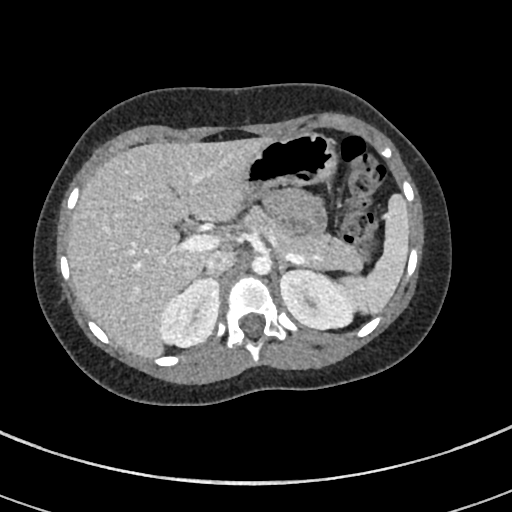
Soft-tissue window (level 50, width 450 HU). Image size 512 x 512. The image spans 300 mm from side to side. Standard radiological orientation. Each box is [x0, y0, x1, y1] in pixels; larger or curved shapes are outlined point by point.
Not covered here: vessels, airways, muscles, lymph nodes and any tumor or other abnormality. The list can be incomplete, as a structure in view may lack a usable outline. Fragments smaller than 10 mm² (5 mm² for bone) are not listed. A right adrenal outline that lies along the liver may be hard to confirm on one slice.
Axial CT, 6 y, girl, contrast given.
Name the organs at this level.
Liver, right kidney, right adrenal gland, spinal canal, pancreas, stomach, small intestine, left adrenal gland, left kidney, spleen and large intestine.
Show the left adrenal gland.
Outline 276,254 284,261 302,267 288,266 285,271 280,274 279,265 275,257.
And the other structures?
Liver: outline 264,137 274,139 252,154 241,170 240,186 245,204 236,216 214,223 191,214 174,225 179,234 177,245 182,251 213,250 197,274 168,298 157,316 163,353 153,358 130,353 92,318 80,301 72,279 68,254 70,225 90,176 114,156 137,146; 84.3 cm²
Right kidney: outline 200,278 212,278 218,285 219,307 213,330 207,338 188,347 166,345 162,340 159,325 165,306 176,294; 10.8 cm²
Right adrenal gland: [197, 271, 219, 280]
Spinal canal: [239, 313, 264, 337]
Pancreas: outline 255,205 261,207 277,230 292,241 304,242 322,234 329,234 339,239 361,260 362,269 358,273 352,273 344,269 318,270 303,265 306,260 297,253 280,254 276,252 274,248 278,242 274,235 264,236 260,233 251,233 241,222 242,216; 9.9 cm²
Stomach: outline 307,132 319,133 332,143 335,163 331,174 317,183 271,187 255,201 247,203 242,182 248,162 275,140; 14.6 cm²
Small intestine: outline 281,187 297,188 322,197 327,216 326,226 322,232 308,239 296,240 287,236 278,228 265,209 261,198 269,190; 9.1 cm²
Left kidney: outline 294,269 320,272 330,276 346,289 354,306 352,321 343,327 331,329 316,329 298,321 286,307 280,290 282,277; 11.9 cm²
Spleen: outline 394,193 401,194 406,204 408,247 405,268 385,306 374,315 361,314 356,309 352,295 337,278 350,274 365,277 374,268 384,252 387,203; 12.6 cm²
Large intestine: outline 351,134 362,136 368,144 367,150 387,168 385,179 371,196 380,223 377,232 380,244 374,259 369,264 337,235 346,200 352,194 347,184 351,166 340,158 339,145 344,137; 14.1 cm²
Bones: [60, 257, 69, 278]; [68, 188, 78, 208]; [89, 322, 108, 342]; [155, 356, 177, 366]; [218, 323, 224, 335]; outline 249,278 257,279 267,288 277,315 283,312 296,328 292,330 282,326 285,333 283,339 275,335 266,335 264,333 266,324 264,315 250,311 241,316 237,321 243,333 241,342 236,342 229,347 228,340 230,333 227,314 230,309 230,292 241,279; [246, 344, 259, 360]; [358, 318, 379, 336]; [382, 148, 390, 157]; [403, 182, 413, 200]; [408, 250, 417, 274]
Skin surface: outline 290,82 326,84 360,97 415,147 433,171 445,199 451,233 449,284 435,321 423,339 394,365 368,377 330,387 269,389 206,405 141,403 109,391 87,375 66,352 47,322 36,293 32,260 34,235 46,196 64,161 82,134 103,113 138,94 185,86 236,88